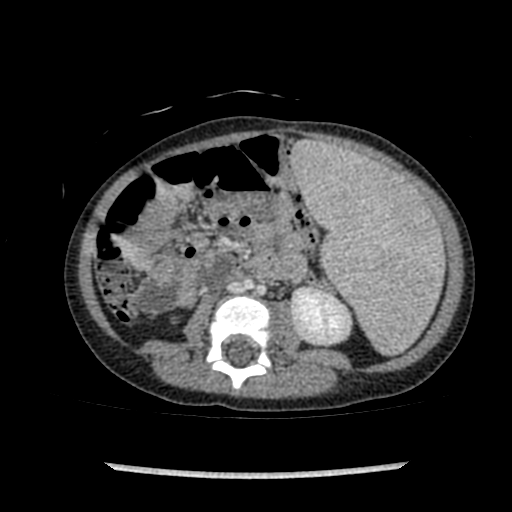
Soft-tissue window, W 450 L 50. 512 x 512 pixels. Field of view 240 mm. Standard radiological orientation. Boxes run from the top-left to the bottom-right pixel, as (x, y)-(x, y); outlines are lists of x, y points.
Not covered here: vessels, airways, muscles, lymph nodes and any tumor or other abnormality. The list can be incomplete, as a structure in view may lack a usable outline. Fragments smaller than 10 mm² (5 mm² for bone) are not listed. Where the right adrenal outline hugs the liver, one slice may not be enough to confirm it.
Pediatric CT, axial slice, male aged 2, with intravenous contrast.
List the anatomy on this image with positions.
Spleen: outline (302, 139) (346, 148) (397, 172) (423, 196) (435, 216) (444, 251) (439, 295) (418, 337) (400, 353) (386, 355) (373, 346) (354, 310) (322, 265) (320, 248) (326, 229) (309, 212) (290, 161) (292, 146)
Small intestine: outline (228, 143) (263, 177) (290, 196) (289, 215) (295, 234) (307, 252) (307, 275) (295, 285) (283, 279) (237, 279) (206, 292) (189, 309) (176, 306) (154, 316) (144, 315) (135, 290) (146, 272) (139, 271) (130, 262) (125, 239) (160, 193) (160, 184) (150, 164) (173, 154)
Large intestine: outline (143, 169) (154, 176) (157, 193) (122, 240) (123, 252) (130, 266) (131, 287) (137, 308) (137, 316) (133, 321) (122, 322) (107, 307) (98, 285) (93, 265) (94, 236) (108, 205) (121, 188); outline (261, 133) (284, 133) (292, 137) (288, 151) (288, 160) (291, 176) (298, 190) (297, 193) (292, 194) (286, 188) (266, 176) (236, 146) (236, 142) (241, 138); outline (295, 201) (301, 201) (303, 203) (309, 217) (319, 229) (320, 245) (318, 251) (318, 259) (316, 261) (311, 260) (309, 250) (298, 235) (294, 225) (292, 219) (292, 209); (308, 272)-(336, 293)
Right kidney: (170, 315)-(180, 324)
Left kidney: outline (303, 286) (314, 287) (331, 294) (349, 310) (352, 318) (352, 328) (349, 336) (344, 341) (335, 345) (323, 346) (310, 343) (298, 335) (292, 321) (290, 302) (292, 292)
Bones: outline (236, 298) (257, 301) (266, 308) (269, 316) (267, 324) (261, 328) (266, 333) (264, 345) (244, 333) (231, 333) (220, 344) (221, 359) (235, 369) (255, 365) (261, 354) (264, 354) (269, 361) (269, 366) (264, 367) (265, 373) (248, 376) (238, 388) (233, 386) (232, 379) (228, 374) (213, 369) (213, 362) (207, 360) (212, 348) (210, 330) (211, 325) (216, 320) (216, 312) (222, 304)
Skin surface: outline (231, 116) (335, 122) (362, 128) (385, 138) (412, 156) (448, 194) (463, 219) (471, 242) (474, 296) (459, 342) (443, 364) (422, 383) (392, 397) (336, 409) (245, 412) (165, 401) (118, 377) (91, 351) (72, 317) (64, 284) (68, 245) (84, 208) (113, 174) (154, 144) (192, 126)